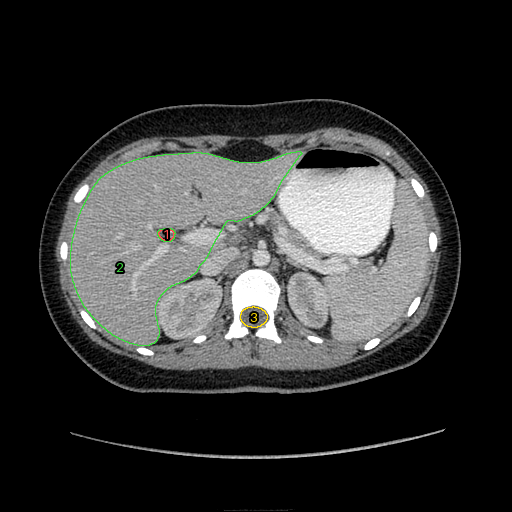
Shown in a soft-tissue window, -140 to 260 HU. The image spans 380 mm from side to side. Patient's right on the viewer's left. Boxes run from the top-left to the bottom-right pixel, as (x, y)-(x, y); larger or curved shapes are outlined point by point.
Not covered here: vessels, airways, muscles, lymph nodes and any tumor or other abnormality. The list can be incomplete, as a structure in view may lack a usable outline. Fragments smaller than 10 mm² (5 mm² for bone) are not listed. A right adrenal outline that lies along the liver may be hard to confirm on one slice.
Axial CT image, girl aged 15, with intravenous and oral contrast.
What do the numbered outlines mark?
1: gallbladder
2: liver
3: spinal canal
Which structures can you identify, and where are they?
- Spinal canal: (240, 306)-(267, 327)
- Liver: outline (296, 151) (302, 153) (270, 201) (253, 215) (238, 221) (228, 220) (197, 271) (160, 296) (155, 306) (159, 335) (154, 343) (137, 345) (119, 339) (102, 327) (83, 306) (70, 272) (71, 242) (80, 210) (94, 184) (105, 173) (138, 158) (163, 154) (201, 152) (239, 162) (260, 162) with a hole (164, 228) (175, 233) (170, 241) (162, 240) (157, 234)
- Gallbladder: (158, 229)-(174, 240)
- Spleen: outline (400, 178) (405, 178) (411, 185) (425, 220) (427, 249) (423, 279) (408, 303) (382, 330) (361, 340) (336, 339) (332, 335) (330, 299) (323, 279) (373, 272) (386, 263) (395, 236) (392, 216)
- Stomach: outline (316, 146) (342, 146) (367, 152) (385, 163) (395, 176) (389, 228) (382, 242) (367, 254) (350, 256) (318, 250) (276, 206) (276, 196) (285, 180) (304, 153)
- Pancreas: outline (271, 211) (273, 211) (280, 217) (311, 248) (320, 253) (316, 255) (307, 252) (296, 245) (269, 216) (269, 212)
- Right kidney: outline (203, 278) (211, 279) (221, 286) (221, 299) (215, 313) (202, 328) (187, 337) (177, 339) (168, 336) (162, 328) (158, 314) (162, 298) (178, 286)
- Left kidney: (287, 272)-(328, 328)
- Skeleton: (60, 242)-(67, 259); (74, 185)-(88, 202); (81, 311)-(95, 327); (137, 347)-(153, 355); (194, 335)-(205, 343); outline (253, 269) (267, 272) (280, 289) (277, 304) (273, 311) (273, 324) (277, 336) (281, 340) (279, 343) (272, 339) (261, 338) (256, 335) (256, 332) (261, 327) (264, 327) (270, 318) (268, 313) (259, 305) (249, 305) (243, 308) (239, 314) (241, 324) (248, 331) (246, 334) (241, 337) (228, 339) (225, 337) (234, 321) (232, 285) (241, 274); (308, 335)-(321, 343); (364, 338)-(379, 349); (407, 297)-(419, 315); (411, 179)-(424, 197); (428, 232)-(437, 251)
- Outer skin contour: outline (309, 98) (355, 104) (393, 124) (427, 159) (447, 191) (459, 231) (459, 277) (447, 319) (429, 350) (401, 369) (356, 383) (305, 393) (149, 393) (125, 389) (96, 373) (57, 330) (40, 282) (38, 255) (44, 218) (50, 200) (67, 172) (109, 130) (149, 110) (184, 104) (267, 104)